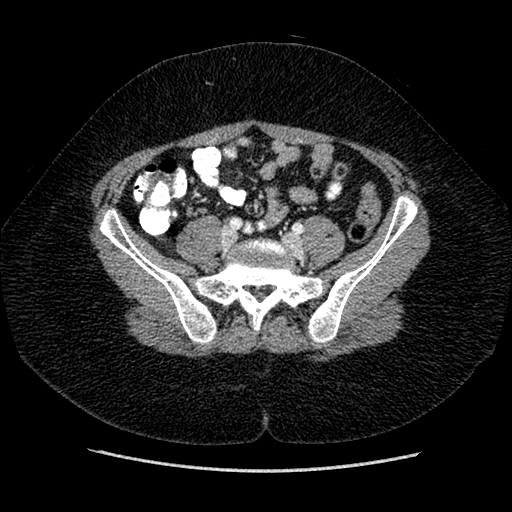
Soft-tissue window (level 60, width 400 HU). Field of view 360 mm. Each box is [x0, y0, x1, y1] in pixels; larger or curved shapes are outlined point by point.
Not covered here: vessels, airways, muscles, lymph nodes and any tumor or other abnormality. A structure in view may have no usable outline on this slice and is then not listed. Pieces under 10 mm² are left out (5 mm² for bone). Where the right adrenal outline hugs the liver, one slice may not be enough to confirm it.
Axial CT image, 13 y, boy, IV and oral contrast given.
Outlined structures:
[{"structure": "large intestine", "location": ["outline 164,157 174,158 183,167 187,177 187,186 184,195 174,198 171,202 177,212 177,218 163,233 151,235 144,231 140,224 139,214 142,204 135,201 132,188 146,164 156,163", "outline 315,161 322,162 326,167 326,172 322,177 314,178 309,172 309,167 311,163", "outline 336,162 342,162 347,167 347,174 345,177 341,179 336,179 332,176 332,168", "outline 366,181 372,182 376,187 377,195 381,203 381,214 379,221 373,228 371,235 364,241 353,242 349,239 346,232 349,225 356,217 355,212 361,197 360,191"], "area": "about 24.0 cm² on this slice"},
{"structure": "small intestine", "location": ["outline 243,135 252,140 251,144 248,146 238,146 236,159 228,159 222,155 217,166 219,170 219,181 222,184 237,190 243,189 246,193 242,205 233,205 226,202 214,188 208,186 197,174 192,163 192,152 199,148 211,146 220,150", "outline 270,186 274,186 278,189 279,196 277,199 281,204 287,206 287,214 274,227 262,232 255,231 250,235 246,235 241,231 244,225 244,221 247,220 254,222 264,216 268,205 265,189", "outline 277,139 281,140 287,146 296,145 300,150 300,155 295,160 291,160 285,166 277,167 275,170 275,175 271,179 264,180 262,179 259,172 261,167 266,162 270,160 274,161 276,159 277,154 273,152 271,148 271,143 273,140", "outline 295,186 304,186 312,190 317,196 317,201 312,203 301,204 292,200 289,196 289,190", "outline 320,143 328,143 333,146 333,150 331,153 332,162 329,167 322,160 313,160 311,157 314,147", "outline 331,180 338,181 341,184 342,189 333,200 327,201 325,198 325,191 328,183"], "area": "about 23.3 cm² on this slice"},
{"structure": "skeleton", "location": ["outline 109,210 115,211 128,238 139,252 159,268 176,275 191,294 205,306 215,324 215,332 209,341 195,341 189,336 166,287 101,231 101,223", "outline 234,263 251,268 288,269 296,276 318,278 321,281 321,292 295,306 281,298 263,315 259,328 255,329 253,316 238,298 224,304 200,293 196,285 201,278 218,274 229,264 with a hole 266,283 274,285 276,289 261,302 242,289 244,284", "outline 255,241 259,243 274,243 276,245 279,245 283,249 283,252 279,253 272,249 262,250 258,245 253,247 253,243", "outline 402,196 411,200 417,208 413,219 369,272 354,286 344,304 335,335 325,341 316,341 309,328 312,316 328,298 332,287 341,276 361,267 375,255 388,231 398,199"]},
{"structure": "outer skin contour", "location": ["outline 249,40 310,44 344,56 385,81 499,196 509,214 510,294 491,352 444,402 394,431 358,441 319,445 283,443 268,436 249,443 225,446 155,441 106,425 73,405 28,366 16,344 1,294 1,227 8,217 83,124 132,78 173,56"]}]